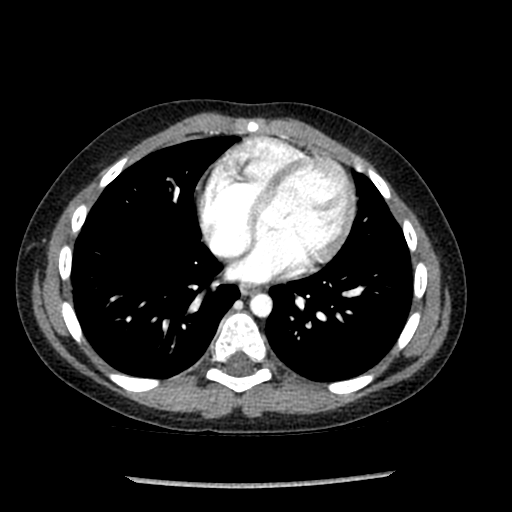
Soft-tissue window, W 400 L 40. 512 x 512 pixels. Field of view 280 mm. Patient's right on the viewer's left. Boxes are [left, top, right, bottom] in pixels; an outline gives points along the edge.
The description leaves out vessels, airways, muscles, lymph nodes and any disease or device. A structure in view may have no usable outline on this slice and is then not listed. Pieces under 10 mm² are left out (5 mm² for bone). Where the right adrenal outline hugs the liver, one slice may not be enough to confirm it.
Axial CT image, male, 5 years old, with intravenous and oral contrast.
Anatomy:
| Structure | Location |
|---|---|
| Spinal canal | [226, 354, 253, 375] |
| Right lung | outline 226,136 233,136 235,140 206,167 193,188 192,196 199,240 212,254 219,270 204,287 197,283 186,286 195,294 183,315 186,317 198,311 208,293 221,285 235,286 239,296 222,315 205,350 184,369 168,377 134,375 117,369 94,348 78,318 72,279 76,240 103,191 129,167 165,148 192,140 with a hole 167,175 180,187 176,204 170,200 171,195 167,191 170,184 165,180 with a hole 115,293 122,296 106,307 107,300 with a hole 129,314 133,319 128,324 115,320 with a hole 164,317 171,322 164,338 161,332 with a hole 174,334 176,335 176,346 174,351 169,354 169,346 |
| Left lung | outline 359,175 377,189 403,235 411,273 409,310 395,340 376,363 350,377 320,381 293,369 272,348 266,333 266,323 274,308 270,290 274,286 309,278 339,252 358,214 with a hole 359,283 368,286 357,298 343,298 339,294 with a hole 293,291 310,295 299,319 292,307 with a hole 317,309 328,316 326,322 315,318 with a hole 336,311 342,312 344,324 333,316 with a hole 308,319 313,324 309,330 303,326 303,321 |
| Heart | outline 255,136 286,138 313,147 337,161 353,183 355,207 349,231 334,255 308,275 270,282 244,278 227,267 204,238 198,215 202,178 229,148 |
| Esophagus | [240, 284, 258, 295] |
| Skeleton | [59, 247, 71, 278]; outline 65,303 70,306 78,322 80,328 79,339 76,339 70,333 64,320 62,314 62,306; [71, 206, 86, 231]; [101, 159, 125, 185]; [112, 375, 156, 391]; outline 265,368 270,373 269,378 242,391 236,391 218,381 210,379 207,376 209,370 215,369 229,376 239,378 251,376 259,370; [214, 314, 264, 360]; [247, 122, 257, 131]; outline 362,376 369,376 370,380 364,386 358,389 348,393 341,394 335,393 330,389 330,386 332,384 352,380; [369, 171, 389, 197]; outline 414,314 417,314 419,316 418,324 408,342 401,347 399,338 408,320; [403, 221, 416, 249]; [414, 264, 427, 296] |
| Outer skin contour | outline 186,99 299,102 317,106 374,133 417,171 453,232 466,286 465,315 457,342 442,368 423,388 379,413 320,432 263,436 181,433 142,423 108,409 66,384 42,361 22,325 15,291 18,253 34,211 68,163 103,131 139,110 |